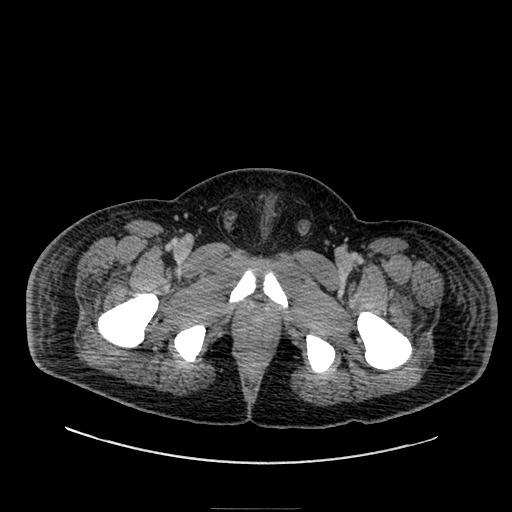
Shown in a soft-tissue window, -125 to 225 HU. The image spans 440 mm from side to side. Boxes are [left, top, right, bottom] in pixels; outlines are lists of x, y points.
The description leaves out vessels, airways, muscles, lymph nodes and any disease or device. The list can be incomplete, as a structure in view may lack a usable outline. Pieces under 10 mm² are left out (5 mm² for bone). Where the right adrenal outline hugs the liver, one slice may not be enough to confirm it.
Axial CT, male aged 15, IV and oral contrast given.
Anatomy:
Rectum: [240, 345, 266, 384]
Prostate: [237, 305, 275, 342]
Right proximal femur: [98, 293, 158, 347]
Left proximal femur: [357, 312, 410, 368]
Other bones: [174, 325, 205, 361]; outline 248,270 255,278 255,287 253,291 240,300 230,301 230,294; outline 269,273 271,273 274,276 286,297 287,305 285,307 274,301 264,291 265,277; [306, 335, 334, 372]
Skin surface: outline 241,168 276,168 305,174 333,190 363,220 423,222 464,244 485,269 497,304 495,338 480,376 470,385 420,411 379,423 280,429 253,423 208,425 147,413 53,377 35,364 26,337 26,287 34,263 56,236 79,219 102,208 148,198 168,200 212,176